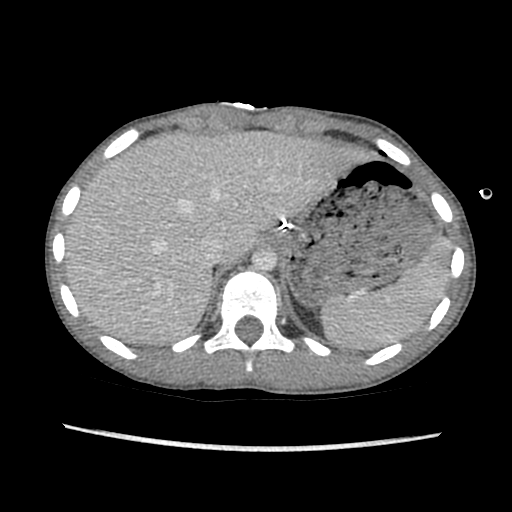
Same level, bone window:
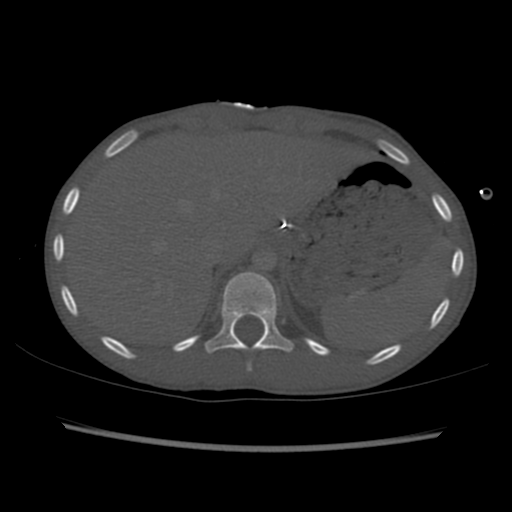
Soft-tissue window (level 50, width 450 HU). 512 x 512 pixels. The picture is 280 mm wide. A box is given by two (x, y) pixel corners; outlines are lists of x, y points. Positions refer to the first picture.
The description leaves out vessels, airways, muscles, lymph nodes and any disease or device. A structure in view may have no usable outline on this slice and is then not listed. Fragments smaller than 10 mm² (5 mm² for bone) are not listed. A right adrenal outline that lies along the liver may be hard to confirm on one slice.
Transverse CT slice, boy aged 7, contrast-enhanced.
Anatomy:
[{"structure": "spinal canal", "location": ["(236, 318)-(261, 341)"]},
{"structure": "left lung", "location": ["outline (382, 152) (394, 165) (409, 177) (412, 183) (409, 188) (405, 190) (378, 190) (376, 188) (370, 188) (365, 191) (353, 192) (346, 195) (338, 194) (336, 186) (340, 178) (353, 167) (378, 158)"]},
{"structure": "liver", "location": ["outline (171, 131) (218, 134) (277, 132) (336, 142) (365, 150) (371, 155) (346, 168) (305, 205) (274, 222) (245, 254) (216, 264) (212, 269) (205, 308) (188, 334) (162, 344) (135, 344) (105, 332) (82, 311) (66, 269) (66, 233) (83, 191) (108, 162) (145, 139)"]},
{"structure": "spleen", "location": ["outline (441, 237) (447, 238) (451, 246) (448, 276) (439, 300) (419, 327) (395, 342) (373, 348) (342, 347) (326, 337) (322, 324) (325, 302) (337, 297) (372, 295) (385, 290) (404, 277)"]},
{"structure": "stomach", "location": ["outline (376, 158) (395, 164) (419, 186) (437, 214) (441, 226) (439, 234) (412, 265) (388, 281) (326, 299) (300, 298) (284, 280) (278, 256) (269, 244) (270, 230) (311, 204) (346, 171)"]},
{"structure": "left adrenal gland", "location": ["(295, 298)-(313, 310)"]},
{"structure": "skeleton", "location": ["(52, 234)-(64, 261)", "(60, 285)-(78, 316)", "outline (75, 186) (80, 191) (79, 198) (73, 210) (66, 215) (62, 211) (63, 201) (67, 193)", "outline (102, 336) (109, 336) (121, 342) (133, 354) (135, 354) (135, 357) (128, 359) (107, 348) (101, 340)", "outline (129, 130) (135, 130) (138, 133) (137, 137) (121, 151) (111, 157) (106, 157) (104, 154) (106, 148) (114, 140)", "(173, 335)-(198, 352)", "outline (247, 271) (261, 274) (273, 287) (277, 303) (274, 323) (279, 333) (293, 343) (290, 351) (276, 348) (252, 349) (263, 333) (263, 324) (259, 318) (248, 313) (242, 316) (234, 326) (234, 333) (247, 346) (247, 349) (221, 348) (211, 353) (206, 351) (204, 344) (219, 332) (224, 321) (221, 306) (225, 286) (234, 276)", "(305, 338)-(329, 356)", "outline (397, 343) (401, 347) (395, 355) (376, 364) (372, 365) (366, 363) (368, 359) (380, 350)", "outline (381, 139) (385, 140) (401, 150) (408, 157) (409, 162) (407, 164) (403, 164) (390, 157) (378, 145) (377, 142)", "(429, 297)-(450, 329)", "outline (434, 193) (439, 194) (448, 204) (452, 213) (452, 217) (449, 221) (442, 219) (434, 207) (431, 200) (431, 197)", "(451, 248)-(464, 277)"]},
{"structure": "outer skin contour", "location": ["outline (209, 102) (300, 106) (356, 114) (387, 126) (412, 147) (460, 203) (475, 249) (473, 292) (458, 323) (437, 347) (411, 368) (374, 387) (334, 394) (292, 395) (252, 390) (181, 391) (154, 387) (114, 371) (76, 341) (54, 307) (45, 271) (46, 231) (60, 190) (87, 155) (121, 126) (151, 114)"]}]